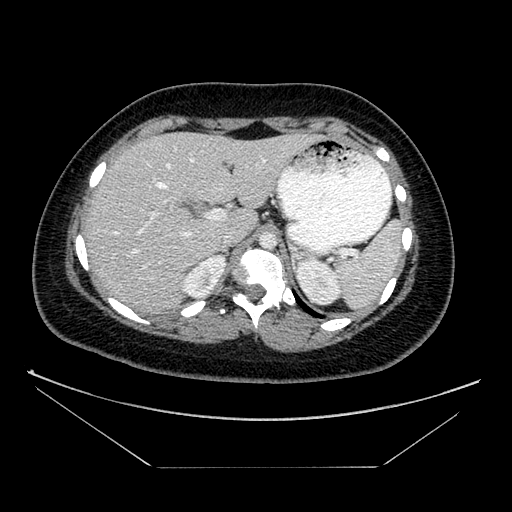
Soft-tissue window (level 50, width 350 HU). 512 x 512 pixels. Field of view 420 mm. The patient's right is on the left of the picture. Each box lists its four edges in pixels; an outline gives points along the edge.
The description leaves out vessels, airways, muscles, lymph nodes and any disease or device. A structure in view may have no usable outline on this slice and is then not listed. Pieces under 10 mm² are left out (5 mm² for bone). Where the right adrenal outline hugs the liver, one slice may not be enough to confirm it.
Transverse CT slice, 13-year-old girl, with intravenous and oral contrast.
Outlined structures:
| Organ or tissue | Where |
|---|---|
| Liver | outline (173, 132) (196, 132) (242, 141) (294, 133) (322, 134) (324, 137) (300, 147) (283, 162) (267, 198) (255, 208) (258, 217) (255, 225) (242, 239) (200, 259) (187, 269) (180, 284) (183, 299) (175, 309) (158, 315) (145, 315) (109, 293) (95, 275) (84, 240) (84, 221) (92, 196) (109, 165) (140, 140) |
| Right kidney | outline (219, 254) (225, 257) (225, 267) (211, 292) (203, 298) (193, 298) (189, 296) (182, 288) (182, 283) (187, 274) (203, 261) |
| Vertebral canal | outline (250, 285) (262, 286) (264, 289) (264, 294) (258, 299) (251, 299) (247, 297) (245, 290) |
| Stomach | outline (327, 138) (349, 142) (377, 160) (391, 183) (392, 202) (384, 221) (367, 240) (317, 255) (296, 246) (289, 239) (276, 199) (275, 185) (283, 166) (293, 155) |
| Left adrenal | outline (287, 241) (301, 251) (314, 255) (315, 257) (299, 258) (294, 264) (294, 272) (292, 268) (291, 252) (287, 244) |
| Left kidney | outline (304, 260) (320, 261) (332, 270) (339, 286) (339, 296) (334, 301) (328, 304) (316, 304) (312, 302) (305, 294) (297, 278) (297, 267) (299, 263) |
| Spleen | outline (393, 218) (397, 218) (401, 224) (399, 253) (393, 271) (372, 301) (361, 307) (352, 308) (344, 299) (337, 270) (344, 262) (360, 253) |
| Bone | outline (78, 236) (81, 236) (84, 242) (88, 264) (87, 269) (80, 262) (76, 252) (75, 241); outline (102, 162) (105, 164) (106, 167) (104, 172) (99, 181) (94, 186) (92, 186) (90, 185) (90, 178) (92, 173); outline (110, 298) (113, 298) (128, 307) (138, 317) (148, 322) (139, 322) (120, 313) (108, 301); outline (198, 301) (203, 301) (204, 305) (197, 313) (187, 317) (181, 313) (183, 309); outline (249, 249) (267, 251) (280, 261) (282, 267) (281, 278) (284, 281) (284, 288) (290, 290) (294, 299) (291, 304) (281, 299) (277, 305) (272, 304) (266, 308) (260, 314) (257, 325) (254, 325) (248, 312) (233, 300) (234, 297) (241, 294) (250, 303) (256, 306) (263, 303) (262, 298) (266, 294) (266, 289) (261, 284) (251, 284) (247, 281) (250, 275) (246, 266) (241, 262) (241, 258); outline (338, 318) (347, 318) (349, 320) (349, 323) (336, 330) (326, 330) (321, 326) (322, 324) (332, 319); left=376, top=148, right=389, bottom=160; outline (392, 278) (395, 278) (395, 284) (393, 289) (388, 298) (384, 302) (380, 303) (383, 291) (387, 283); left=395, top=185, right=405, bottom=201; outline (405, 228) (408, 228) (411, 231) (412, 236) (411, 242) (407, 249) (403, 246) (402, 243) (402, 234) |
| Body surface (skin) | outline (195, 82) (310, 82) (336, 86) (374, 104) (411, 139) (429, 167) (443, 199) (455, 257) (453, 286) (447, 308) (437, 327) (419, 347) (394, 365) (363, 377) (301, 385) (239, 385) (178, 379) (140, 371) (74, 347) (46, 326) (34, 299) (32, 256) (42, 213) (63, 170) (86, 140) (127, 105) (156, 90) |